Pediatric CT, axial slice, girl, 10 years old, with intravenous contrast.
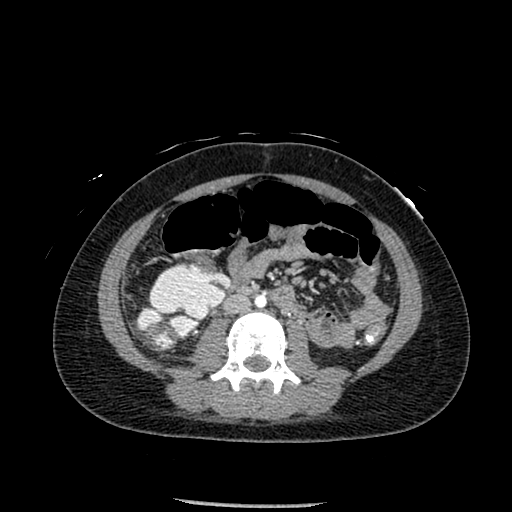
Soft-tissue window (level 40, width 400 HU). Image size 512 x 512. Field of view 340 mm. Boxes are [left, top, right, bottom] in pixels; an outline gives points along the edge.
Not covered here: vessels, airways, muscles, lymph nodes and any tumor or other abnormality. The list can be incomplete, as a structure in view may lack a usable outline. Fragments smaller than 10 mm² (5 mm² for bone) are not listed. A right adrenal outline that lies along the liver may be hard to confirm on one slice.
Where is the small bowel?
Outline 250,209 277,228 321,225 353,236 357,242 358,265 376,277 374,293 391,311 384,318 360,328 355,335 353,349 323,348 309,340 307,330 299,321 278,309 268,292 278,286 291,285 297,300 308,311 325,308 341,320 348,321 365,300 365,294 351,281 355,269 348,260 333,257 321,261 307,258 275,262 260,280 233,288 227,258 240,240 244,214.
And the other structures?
Large bowel: outline 186,261 223,273 229,278 229,284 220,304 190,332 169,349 157,350 139,329 137,318 148,303 150,291 159,275 168,267; outline 267,178 307,188 327,201 341,202 363,212 382,242 380,272 377,275 359,262 358,240 351,233 319,223 274,225 254,207 248,207 241,215 239,239 235,245 218,253 193,252 174,257 166,254 160,240 160,229 170,209 203,194 229,192; outline 379,321 386,322 386,330 382,339 373,345 366,345 363,340 365,329 369,325
Bone: outline 255,312 271,316 281,326 286,342 283,352 284,362 299,380 296,384 285,379 277,393 274,392 273,382 269,378 260,380 242,378 239,389 236,391 227,378 214,380 211,377 226,364 229,351 227,338 234,323 242,316 with a hole 254,352 264,355 271,362 266,370 252,372 243,365 244,359
Body surface (skin): outline 242,140 295,140 327,146 365,165 416,207 453,270 469,321 469,358 463,380 450,402 434,417 406,431 362,439 315,443 218,441 152,435 117,427 89,412 68,391 54,360 54,313 70,265 93,227 128,187 157,166 200,146